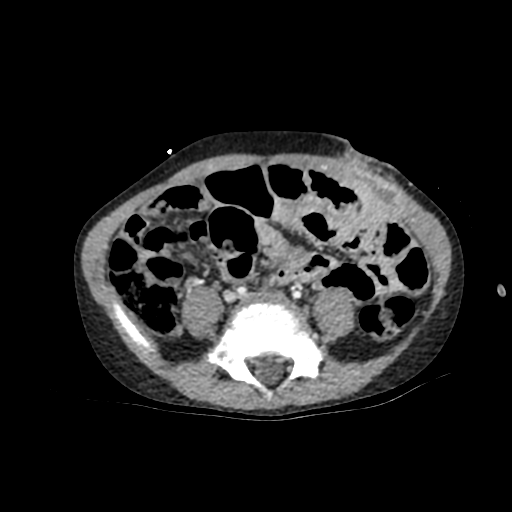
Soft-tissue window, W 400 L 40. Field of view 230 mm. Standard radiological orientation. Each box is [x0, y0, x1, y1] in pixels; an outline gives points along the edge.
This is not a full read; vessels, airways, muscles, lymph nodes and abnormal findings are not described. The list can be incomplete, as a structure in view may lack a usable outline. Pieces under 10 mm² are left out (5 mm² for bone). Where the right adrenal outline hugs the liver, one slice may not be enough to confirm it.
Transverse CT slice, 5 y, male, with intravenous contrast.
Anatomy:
Large intestine at outline 118,236 131,243 143,256 167,256 183,265 177,322 171,337 159,337 140,325 112,291 106,262 109,246; [357, 294, 415, 341]. Small intestine: outline 252,163 288,163 320,170 374,196 420,244 430,272 426,286 416,295 385,292 356,303 345,290 318,289 312,280 295,280 279,285 275,277 278,265 262,253 256,256 248,279 228,283 222,279 203,242 184,243 167,254 144,254 120,233 124,220 162,190 175,184 197,181 210,172. Bones: outline 115,305 117,305 120,308 125,316 143,337 148,344 147,346 138,343 132,338 117,317; outline 253,304 281,306 297,321 297,331 304,332 321,354 314,377 299,375 290,378 293,359 276,351 263,351 257,355 246,356 243,360 260,387 233,378 220,365 209,361 209,354 221,342 226,331 233,328 232,322 238,312. The skin surface is at outline 254,130 311,131 341,138 398,170 451,223 463,260 463,287 457,315 435,357 402,385 350,403 280,417 259,417 146,398 118,381 98,358 82,322 74,281 76,243 85,224 105,204 178,150 215,134.